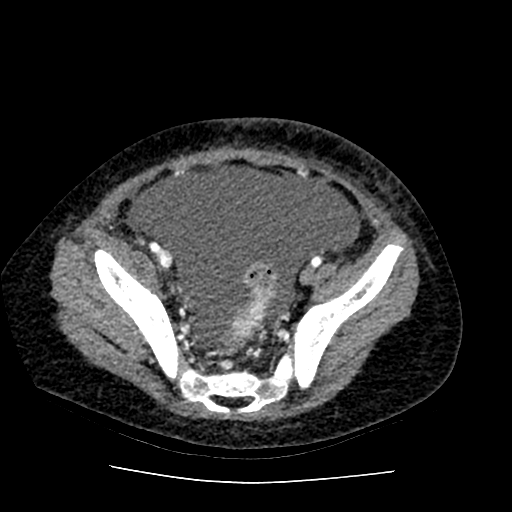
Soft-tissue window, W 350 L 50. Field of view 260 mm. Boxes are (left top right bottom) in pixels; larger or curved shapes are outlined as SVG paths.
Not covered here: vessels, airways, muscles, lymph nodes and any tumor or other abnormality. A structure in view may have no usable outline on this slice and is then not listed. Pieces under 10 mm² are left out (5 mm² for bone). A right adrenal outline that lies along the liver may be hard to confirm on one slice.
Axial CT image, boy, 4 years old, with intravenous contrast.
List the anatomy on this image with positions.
| Label | Position |
|---|---|
| Large intestine | outline M258 258L269 261L277 268L279 273V280L271 298L265 321L240 351L228 357L220 356L215 353V348L250 295V290L243 283V276L249 266Z |
| Bones | outline M98 250L108 253L128 274L161 302L177 348L175 377L169 376L164 371L137 324L103 286L95 264V253Z; outline M285 356L290 359L292 371L286 380L287 386L284 394L255 411L245 412L240 410L254 401L256 398L253 395L226 396L211 393L207 398L228 410L225 412L213 411L203 402L191 400L185 395L181 387L182 375L188 370L206 378L244 372L258 380L272 378Z; outline M389 244L402 249L385 283L366 304L336 328L322 352L311 381L307 386H301L294 374V347L298 324L312 307L329 302L350 289Z |
| Skin surface | outline M241 116L285 118L330 130L379 159L421 206L437 235L455 282L461 308V340L449 375L419 404L390 419L328 441L289 448L234 451L191 445L130 427L60 399L46 392L33 379L1 300V267L71 189L124 148L178 124Z |